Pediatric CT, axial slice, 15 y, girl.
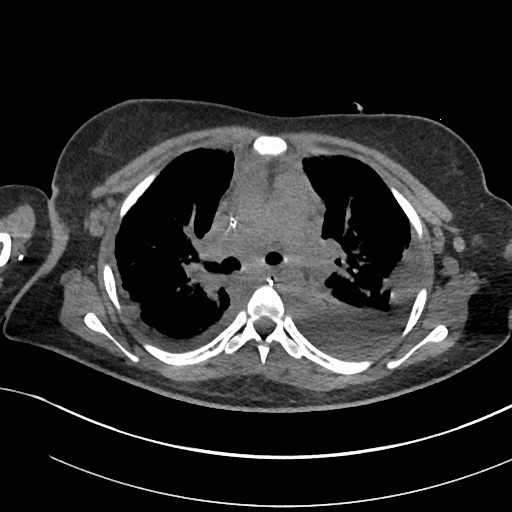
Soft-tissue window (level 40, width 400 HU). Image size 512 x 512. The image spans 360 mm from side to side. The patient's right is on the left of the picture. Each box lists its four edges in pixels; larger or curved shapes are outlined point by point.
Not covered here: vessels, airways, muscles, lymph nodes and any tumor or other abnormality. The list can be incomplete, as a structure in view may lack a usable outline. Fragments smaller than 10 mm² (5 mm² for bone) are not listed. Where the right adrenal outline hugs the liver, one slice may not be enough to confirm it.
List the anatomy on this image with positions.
The spinal canal is at left=256, top=317, right=273, bottom=334. Right lung at outline (200, 148) (231, 153) (233, 171) (217, 202) (211, 225) (200, 237) (194, 232) (196, 205) (192, 206) (189, 220) (181, 230) (193, 253) (180, 265) (188, 286) (192, 289) (199, 287) (217, 307) (220, 306) (218, 292) (221, 289) (229, 303) (206, 327) (200, 327) (187, 336) (172, 337) (144, 321) (141, 303) (123, 287) (116, 258) (116, 236) (123, 218) (160, 173) (178, 156). The left lung is at outline (323, 156) (353, 158) (367, 165) (388, 188) (409, 224) (409, 240) (400, 258) (381, 279) (379, 293) (387, 293) (389, 297) (384, 309) (343, 301) (327, 285) (326, 281) (333, 274) (353, 282) (351, 272) (356, 274) (359, 269) (338, 241) (322, 235) (326, 205) (304, 170) (303, 161) with a hole (348, 204) (352, 215) (344, 233) (343, 219). The thymus is at left=240, top=153, right=269, bottom=173. Esophagus: left=263, top=273, right=277, bottom=287. The skeleton is at left=0, top=233, right=10, bottom=265; outline (89, 313) (92, 313) (99, 320) (105, 330) (125, 350) (136, 357) (137, 360) (135, 361) (129, 357) (104, 333) (89, 327) (84, 321) (84, 318); outline (106, 266) (110, 269) (113, 276) (115, 285) (115, 295) (119, 307) (116, 306) (110, 298) (105, 287) (104, 268); outline (150, 176) (153, 176) (150, 183) (126, 211) (123, 214) (121, 214) (122, 206) (128, 196) (140, 183); outline (264, 286) (271, 287) (281, 301) (283, 313) (279, 319) (282, 322) (286, 317) (290, 318) (296, 329) (316, 349) (343, 362) (367, 362) (368, 365) (355, 373) (340, 373) (304, 355) (295, 357) (275, 339) (268, 344) (263, 362) (258, 347) (259, 341) (254, 337) (247, 339) (229, 353) (222, 349) (204, 360) (182, 365) (166, 363) (146, 348) (151, 346) (170, 354) (184, 354) (207, 345) (242, 311) (247, 321) (252, 316) (248, 312) (248, 303) (256, 290) with a hole (262, 315) (271, 317) (277, 323) (265, 341) (260, 339) (251, 323) with a hole (246, 320) (247, 325) (243, 332) (230, 340) (229, 338); left=254, top=136, right=285, bottom=153; outline (439, 325) (442, 325) (447, 330) (447, 334) (443, 339) (439, 341) (427, 341) (417, 347) (398, 365) (394, 367) (388, 366) (389, 362) (401, 359); outline (393, 189) (400, 194) (415, 211) (421, 225) (420, 234) (418, 233) (409, 217) (398, 202) (394, 195); outline (422, 290) (424, 290) (426, 294) (422, 310) (415, 323) (407, 332) (404, 333) (416, 298). The outer skin contour is at outline (134, 98) (203, 100) (275, 116) (341, 114) (354, 110) (364, 114) (409, 114) (446, 126) (462, 138) (477, 157) (487, 189) (511, 207) (510, 339) (478, 363) (442, 381) (389, 399) (323, 411) (248, 413) (177, 401) (59, 353) (5, 335) (0, 325) (0, 187) (23, 184) (47, 188) (72, 135) (99, 112).